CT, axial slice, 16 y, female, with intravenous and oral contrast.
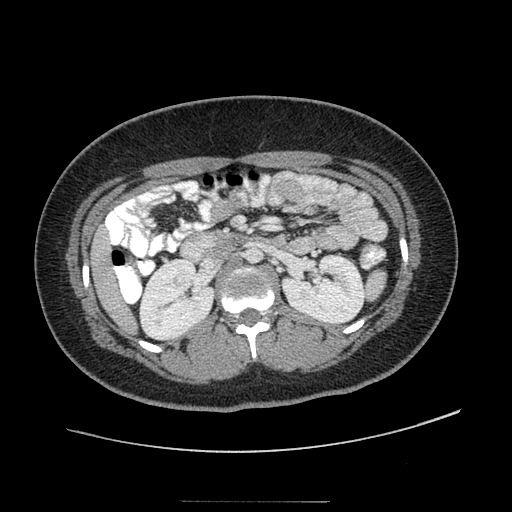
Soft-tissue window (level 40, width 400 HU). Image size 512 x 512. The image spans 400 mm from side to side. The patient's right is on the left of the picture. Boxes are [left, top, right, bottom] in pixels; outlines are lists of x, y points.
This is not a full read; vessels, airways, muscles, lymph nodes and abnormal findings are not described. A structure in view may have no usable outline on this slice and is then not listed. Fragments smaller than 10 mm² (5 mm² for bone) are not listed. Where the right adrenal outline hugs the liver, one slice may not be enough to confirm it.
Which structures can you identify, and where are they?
| Organ or tissue | Where |
|---|---|
| Liver | outline 101,223 105,226 109,236 110,262 118,290 137,325 137,332 135,334 126,332 114,322 102,304 94,286 90,265 90,252 94,234; 13.8 cm² |
| Small intestine | outline 288,170 323,176 367,193 387,225 385,238 376,242 361,237 348,250 319,248 296,255 286,249 291,240 306,235 314,228 336,224 340,218 325,207 315,207 311,215 305,215 264,204 243,207 215,225 184,237 171,253 162,250 141,257 111,240 106,224 109,213 117,205 144,192 186,181 195,181 205,190 218,183 239,189 248,182 258,182 262,174 273,175; 81.5 cm² |
| Large intestine | outline 116,246 123,248 136,257 151,260 156,265 155,268 141,280 141,293 137,300 132,303 128,303 125,300 114,269 112,251; [200, 173, 215, 186]; [220, 168, 260, 187]; [360, 243, 385, 269]; 16.3 cm² |
| Right kidney | outline 175,259 186,260 194,266 195,274 190,289 196,292 211,287 213,302 209,313 196,325 172,339 154,339 141,325 142,296 152,274 166,262; 25.7 cm² |
| Duodenum | outline 202,232 214,232 223,236 231,237 232,240 224,241 216,245 207,251 197,262 193,262 184,258 180,254 180,248 183,242 189,237; outline 279,235 282,235 285,238 285,244 283,246 278,246 260,239 251,238 252,236 273,238; 6.9 cm² |
| Spinal canal | [239, 309, 260, 325] |
| Left kidney | outline 328,255 340,256 351,262 359,273 363,287 363,303 360,309 351,319 341,323 320,321 295,308 289,303 282,286 284,278 302,280 314,286 319,284 322,280 319,262; 22.5 cm² |
| Spleen | [365, 269, 386, 301]; 3.2 cm² |
| Bones | [83, 266, 89, 285]; [139, 341, 161, 351]; outline 268,291 271,291 273,293 274,298 272,303 264,310 259,310 249,306 237,313 232,313 226,310 222,304 223,298 240,300 248,297 257,297 258,299 261,299 268,294; outline 260,321 266,323 268,325 268,328 256,334 256,355 255,357 253,357 247,336 244,333 238,333 236,329 240,324 251,327; [344, 320, 363, 333]; [400, 239, 407, 260] |
| Skin surface | outline 226,96 307,98 361,112 406,140 441,184 453,214 457,236 453,289 428,339 390,375 349,393 295,405 255,406 229,412 182,411 147,405 111,391 78,368 54,338 38,295 34,249 42,211 62,172 92,141 131,118 175,104 |